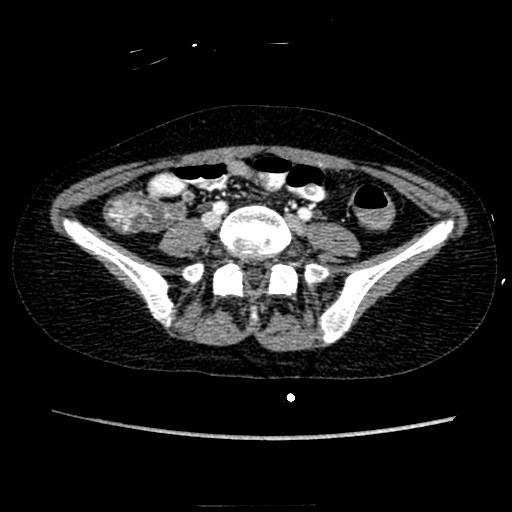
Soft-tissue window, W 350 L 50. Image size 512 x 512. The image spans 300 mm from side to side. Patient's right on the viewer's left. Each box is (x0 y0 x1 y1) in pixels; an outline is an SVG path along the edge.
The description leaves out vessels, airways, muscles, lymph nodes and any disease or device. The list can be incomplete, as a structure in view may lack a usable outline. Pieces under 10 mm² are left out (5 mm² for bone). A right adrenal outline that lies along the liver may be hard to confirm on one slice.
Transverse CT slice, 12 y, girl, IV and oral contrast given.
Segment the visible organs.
[{"structure": "large intestine", "location": ["outline M185 190L192 192L194 195L193 199L187 204L185 216L161 230L123 233L111 227L103 215V207L106 201L124 192L139 191L160 202L175 203L182 199V193Z", "(350 182 395 231)"]},
{"structure": "small intestine", "location": ["outline M268 155L328 170L332 181L325 198L319 202L311 201L293 193L284 184L274 192L267 191L239 176H231L226 186L218 190L209 191L189 184L177 195L163 198L152 197L146 190L152 177L174 166L230 160L252 161Z"]},
{"structure": "bones", "location": ["outline M66 221L78 224L117 252L154 270L166 284V295L171 303L169 313L165 317H156L141 290L124 270L109 258L78 243L67 231L65 226Z", "(184 264 202 281)", "(214 264 241 295)", "(220 206 290 253)", "(270 264 297 294)", "(306 264 327 281)", "outline M447 222L451 223V228L440 242L407 257L386 271L364 294L349 326L332 341H327L324 338L322 317L339 299L346 280L351 274L395 257L433 228Z"]},
{"structure": "skin surface", "location": ["outline M228 104L299 106L338 114L382 132L466 182L485 207L497 253V283L493 298L473 333L456 349L433 363L382 379H249L185 371H143L93 359L49 337L22 304L12 275V246L16 229L34 191L45 178L71 162L179 116Z"]}]